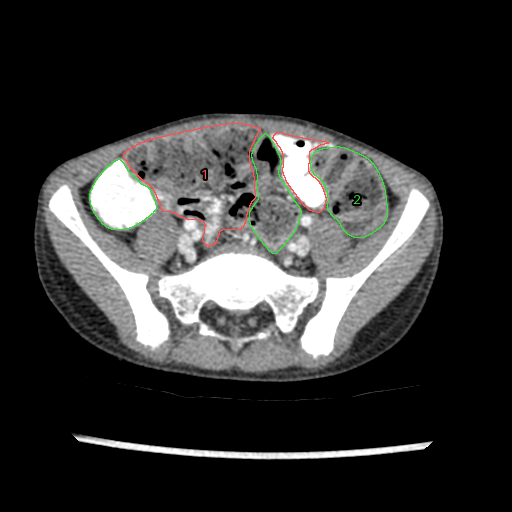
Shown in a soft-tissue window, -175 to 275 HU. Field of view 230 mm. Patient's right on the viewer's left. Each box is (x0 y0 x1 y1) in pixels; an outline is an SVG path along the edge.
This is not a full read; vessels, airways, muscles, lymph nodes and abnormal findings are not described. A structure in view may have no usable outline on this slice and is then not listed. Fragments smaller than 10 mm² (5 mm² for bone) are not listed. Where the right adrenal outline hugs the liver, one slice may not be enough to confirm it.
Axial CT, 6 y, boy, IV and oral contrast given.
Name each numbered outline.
1: small intestine
2: large intestine
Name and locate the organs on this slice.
- Large intestine: outline M117 159H120L127 169L150 189L156 204L153 213L126 229H111L102 224L93 212L89 200L90 190L97 177Z; outline M264 133L270 137L279 154L281 161L279 176L301 210L294 232L276 253L267 249L249 222V211L258 198L257 174L251 153Z; outline M336 146L368 158L379 172L384 185L387 217L378 229L364 237L347 234L330 214L326 206L328 198L325 186L310 167L313 152Z; 23.9 cm²
- Small intestine: outline M227 123L260 128L249 151L255 198L243 227L221 230L216 242L208 246L202 241L204 223L163 211L153 189L132 171L123 153L152 138Z; outline M276 132L328 142L319 145L309 152L308 170L321 184L326 197L324 208L321 211H312L304 206L286 182L282 172V152L272 138Z; 25.9 cm²
- Bones: outline M63 185L69 188L79 216L98 247L121 268L143 273L148 277L145 287L151 302L167 321L168 329L167 338L156 347L152 348L137 340L134 314L120 285L92 251L49 208L52 196Z; outline M231 252L259 256L290 276L317 280L315 298L302 308L289 331H283L277 325L276 314L264 299L247 309H229L208 299L198 309V321L184 323L171 301L160 295L158 282L163 277L183 274L210 258Z; (200 324 216 335); outline M412 189L419 191L429 204L417 227L356 291L338 323L331 351L327 355L320 354L314 357L301 346V338L308 322L321 309L325 297L326 279L351 277L371 262L392 234Z
- Skin surface: outline M209 113L271 114L312 122L384 152L429 182L437 196L442 217L439 263L417 319L390 349L347 372L308 381L278 383L205 379L149 369L117 359L82 338L60 315L40 280L34 247L36 206L46 179L60 165L80 154L167 122Z